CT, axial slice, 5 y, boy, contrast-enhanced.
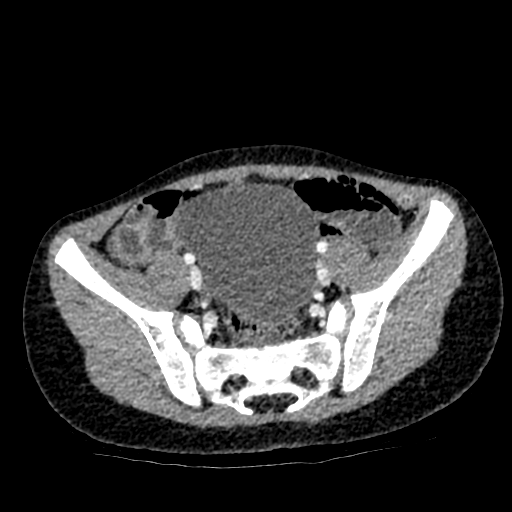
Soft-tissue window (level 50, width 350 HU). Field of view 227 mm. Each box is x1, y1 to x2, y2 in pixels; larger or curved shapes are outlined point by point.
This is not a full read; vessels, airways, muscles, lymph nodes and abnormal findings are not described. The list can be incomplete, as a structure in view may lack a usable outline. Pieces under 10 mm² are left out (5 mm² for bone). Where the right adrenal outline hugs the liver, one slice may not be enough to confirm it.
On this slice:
- Small intestine: outline [335, 174, 347, 174, 363, 180, 397, 202, 403, 213, 403, 227, 392, 245, 383, 250, 373, 250, 345, 235, 320, 238, 313, 212, 295, 192, 271, 181, 250, 181, 207, 191, 186, 200, 173, 219, 178, 251, 168, 252, 135, 268, 116, 263, 106, 252, 106, 240, 116, 224, 142, 198, 161, 188, 182, 190, 207, 182, 230, 182, 251, 175, 286, 181]; about 20.9 cm² on this slice
- Urinary bladder: outline [258, 183, 278, 185, 293, 193, 313, 216, 318, 232, 316, 284, 292, 315, 273, 322, 241, 315, 211, 294, 205, 287, 197, 257, 178, 240, 175, 229, 179, 211, 190, 200, 225, 188]; about 29.3 cm² on this slice
- Large intestine: outline [226, 308, 244, 318, 271, 324, 284, 322, 297, 315, 301, 321, 301, 327, 292, 335, 274, 341, 258, 342, 237, 340, 231, 336, 226, 326, 224, 313]; about 3.1 cm² on this slice
- Skeleton: outline [70, 238, 91, 267, 124, 297, 141, 308, 173, 314, 174, 333, 194, 367, 196, 354, 202, 348, 186, 341, 180, 328, 186, 315, 198, 324, 205, 347, 262, 350, 266, 346, 279, 346, 326, 334, 330, 311, 339, 302, 346, 318, 343, 329, 332, 334, 339, 342, 340, 360, 334, 376, 327, 380, 328, 389, 290, 412, 288, 407, 298, 400, 291, 391, 252, 394, 243, 400, 243, 405, 252, 412, 243, 414, 230, 405, 213, 401, 214, 392, 219, 390, 205, 389, 194, 370, 199, 404, 184, 402, 169, 388, 137, 323, 55, 261, 56, 254] with a hole [295, 365, 306, 366, 324, 381, 312, 388, 285, 383] with a hole [232, 373, 244, 374, 253, 384, 238, 395, 226, 394, 219, 387]; outline [432, 200, 442, 202, 453, 217, 435, 248, 389, 301, 371, 369, 357, 387, 346, 391, 343, 388, 344, 345, 355, 315, 351, 296, 378, 288, 397, 269, 421, 231]
- Outer skin contour: outline [262, 144, 306, 146, 370, 168, 436, 180, 452, 187, 467, 200, 493, 246, 503, 292, 499, 330, 481, 373, 459, 398, 422, 421, 382, 437, 338, 446, 244, 456, 197, 457, 116, 447, 77, 430, 55, 411, 43, 395, 26, 353, 24, 294, 42, 238, 65, 216, 127, 191, 187, 158, 223, 148]